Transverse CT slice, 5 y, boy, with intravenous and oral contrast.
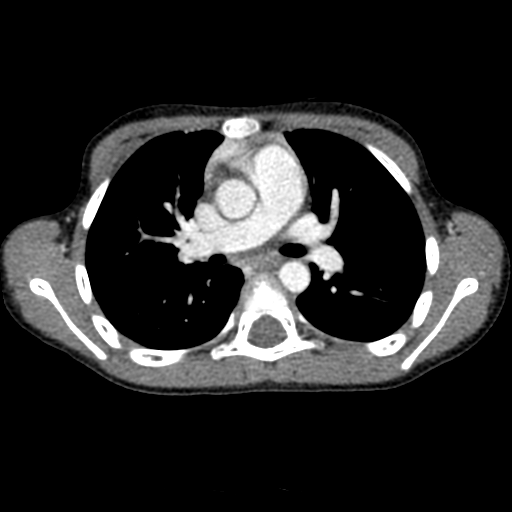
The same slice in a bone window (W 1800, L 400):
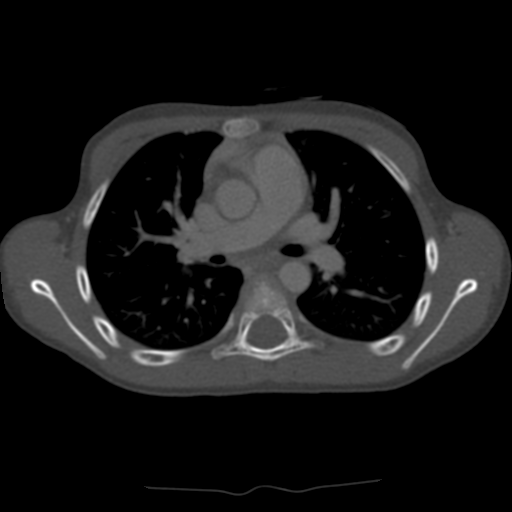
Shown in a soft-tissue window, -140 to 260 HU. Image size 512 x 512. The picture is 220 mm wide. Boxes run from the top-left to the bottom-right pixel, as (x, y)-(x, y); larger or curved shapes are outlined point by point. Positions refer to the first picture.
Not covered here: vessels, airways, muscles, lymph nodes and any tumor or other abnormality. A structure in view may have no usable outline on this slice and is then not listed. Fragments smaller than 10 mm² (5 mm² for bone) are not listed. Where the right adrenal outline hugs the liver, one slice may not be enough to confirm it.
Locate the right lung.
Outline (203, 131) (214, 132) (220, 140) (205, 162) (201, 191) (190, 214) (185, 215) (176, 201) (163, 204) (176, 223) (164, 240) (174, 248) (176, 260) (185, 269) (198, 264) (230, 266) (239, 270) (242, 282) (225, 322) (211, 337) (183, 347) (153, 347) (122, 332) (102, 308) (87, 268) (88, 236) (108, 188) (138, 150) (167, 134) (187, 135).
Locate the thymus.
Outline (266, 131) (276, 131) (280, 133) (287, 145) (279, 141) (268, 141) (251, 145) (244, 152) (233, 155) (225, 161) (219, 162) (213, 170) (212, 182) (210, 187) (206, 188) (204, 186) (204, 175) (208, 162) (216, 149) (226, 139) (247, 140).
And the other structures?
Spinal canal: (251, 318)-(283, 347)
Left lung: outline (298, 131) (327, 132) (364, 149) (397, 183) (415, 212) (423, 238) (421, 286) (405, 319) (381, 337) (358, 339) (331, 333) (312, 322) (298, 305) (298, 298) (314, 280) (324, 284) (333, 295) (346, 290) (343, 285) (345, 259) (334, 243) (334, 236) (341, 227) (339, 190) (336, 187) (331, 189) (329, 208) (325, 213) (316, 209) (314, 179) (289, 138)
Esophagus: (261, 257)-(280, 267)
Skeleton: outline (34, 278) (40, 278) (45, 280) (49, 284) (59, 304) (72, 323) (105, 354) (106, 356) (104, 359) (99, 358) (70, 329) (59, 311) (46, 297) (38, 295) (31, 290) (29, 283) (30, 280); (75, 264)-(91, 303); (82, 180)-(107, 228); (92, 315)-(120, 347); (130, 349)-(185, 366); outline (260, 282) (284, 294) (297, 335) (303, 341) (312, 342) (314, 346) (289, 353) (274, 360) (261, 360) (241, 354) (223, 355) (214, 358) (212, 356) (213, 350) (222, 350) (223, 348) (220, 346) (229, 345) (235, 339) (240, 318) (246, 309) (246, 303) (254, 293) (254, 288) with a hole (265, 312) (278, 318) (288, 334) (287, 339) (282, 343) (265, 349) (253, 346) (246, 341) (251, 323); (223, 118)-(257, 135); (223, 314)-(233, 332); outline (369, 146) (379, 150) (399, 168) (409, 183) (409, 191) (407, 191) (400, 184) (370, 150) (368, 147); (368, 333)-(405, 355); outline (469, 277) (474, 278) (477, 281) (477, 289) (474, 292) (464, 296) (457, 302) (438, 332) (416, 356) (411, 364) (406, 369) (404, 369) (401, 365) (437, 325) (448, 307) (458, 284) (463, 279); (412, 291)-(432, 326); (426, 237)-(439, 273)
Outer skin contour: outline (301, 99) (354, 104) (375, 110) (397, 122) (416, 143) (439, 190) (454, 202) (484, 217) (510, 244) (510, 297) (488, 331) (468, 350) (408, 383) (382, 390) (158, 395) (128, 389) (105, 379) (29, 333) (7, 310) (1, 301) (1, 236) (26, 220) (57, 210) (72, 197) (86, 148) (95, 135) (113, 120) (132, 110) (155, 104) (253, 106)